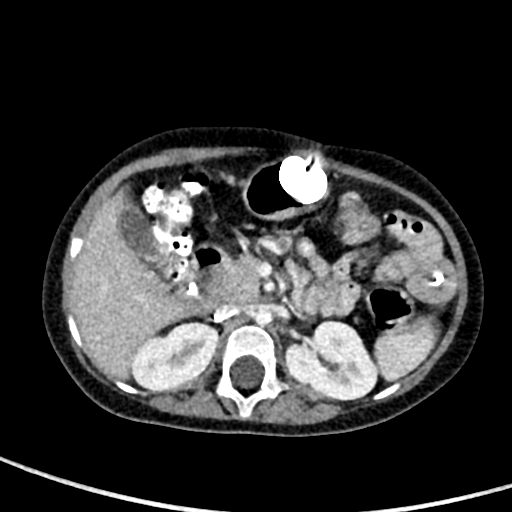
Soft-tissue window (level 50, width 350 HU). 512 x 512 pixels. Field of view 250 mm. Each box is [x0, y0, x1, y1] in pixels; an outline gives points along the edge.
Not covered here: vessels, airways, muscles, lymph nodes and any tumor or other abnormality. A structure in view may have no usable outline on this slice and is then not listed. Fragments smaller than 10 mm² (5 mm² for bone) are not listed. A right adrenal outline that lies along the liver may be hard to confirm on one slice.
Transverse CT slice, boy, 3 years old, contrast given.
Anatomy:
The liver is at outline 126,184 132,189 131,199 114,219 124,245 157,289 169,295 177,293 187,306 195,310 207,309 208,313 205,317 177,319 161,327 134,350 129,374 120,380 104,373 90,356 73,314 72,294 76,261 88,230 101,207. The gallbladder is at [117, 206, 155, 257]. Right kidney: outline 187,323 206,324 217,332 217,343 205,368 193,378 166,389 150,389 138,383 132,372 132,361 136,351 151,339 165,337 173,329. Large bowel at outline 192,167 203,168 211,173 214,192 193,199 195,220 192,225 194,240 191,271 176,291 168,293 156,285 142,267 142,260 154,256 158,250 141,195 148,186; [332, 192, 382, 245]; [366, 284, 416, 333]. Duodenum: [179, 241, 229, 308]. Pancreas: [221, 255, 260, 304]. Vertebral canal: [230, 356, 263, 387]. Stomach: outline 289,155 299,156 324,171 329,182 327,195 317,208 307,213 277,220 258,217 244,202 246,181 256,169. Small bowel: outline 265,233 306,236 329,263 350,248 377,243 382,254 359,257 351,262 349,276 360,285 361,290 349,315 310,322 292,305 292,279 281,259 258,243 258,238; outline 390,209 403,210 435,226 443,237 443,253 455,266 457,293 442,317 443,330 434,348 436,331 431,324 410,327 418,314 413,296 398,283 372,280 378,262 387,254 403,248 384,225 383,213. The left kidney is at outline 328,321 348,325 375,365 375,383 361,397 344,400 326,395 309,384 298,381 288,370 288,348 296,344 309,345 317,326. Spleen: [374, 324, 435, 381]. Bone at [69, 318, 80, 344]; [71, 238, 82, 256]; [117, 382, 135, 392]; outline 250,326 263,330 272,341 275,359 274,380 280,389 274,397 268,396 257,400 251,407 249,414 243,416 240,414 237,402 234,399 220,395 217,391 223,375 223,362 230,336 234,331 with a hole 249,354 262,363 265,374 261,389 244,397 231,386 229,367 236,358; [375, 384, 397, 398]. Body surface (skin): outline 194,125 266,126 376,150 403,161 426,177 460,217 481,265 481,323 473,347 460,369 430,396 391,419 362,429 327,435 285,437 188,431 125,419 91,400 61,363 46,331 42,285 50,245 75,197 108,161 148,136.